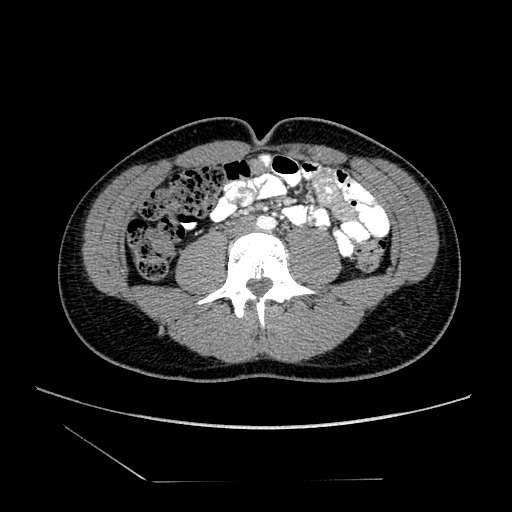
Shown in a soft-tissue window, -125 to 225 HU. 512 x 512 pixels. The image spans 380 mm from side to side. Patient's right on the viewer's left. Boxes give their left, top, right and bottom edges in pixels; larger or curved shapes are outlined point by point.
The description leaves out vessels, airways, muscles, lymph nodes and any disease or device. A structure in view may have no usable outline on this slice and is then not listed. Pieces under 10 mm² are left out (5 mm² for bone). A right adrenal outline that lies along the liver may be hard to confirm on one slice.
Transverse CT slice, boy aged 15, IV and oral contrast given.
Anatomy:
The large intestine is at outline (213, 165) (222, 166) (225, 174) (219, 198) (212, 209) (184, 235) (167, 275) (155, 282) (146, 281) (138, 274) (132, 261) (124, 232) (126, 225) (163, 178) (180, 170); left=355, top=238, right=388, bottom=274. Small intestine at outline (261, 152) (274, 152) (302, 162) (345, 170) (383, 208) (390, 223) (390, 232) (386, 236) (363, 241) (345, 259) (328, 227) (295, 225) (284, 216) (282, 208) (309, 200) (304, 189) (253, 203) (219, 222) (212, 221) (209, 215) (219, 202) (226, 183) (222, 165). Skeleton: outline (251, 234) (278, 239) (285, 251) (290, 275) (295, 282) (309, 290) (307, 293) (281, 301) (266, 299) (263, 302) (262, 320) (258, 316) (257, 304) (273, 284) (262, 274) (246, 282) (246, 287) (253, 297) (245, 302) (241, 316) (236, 314) (233, 303) (228, 297) (202, 301) (225, 283) (231, 247) (241, 238). The outer skin contour is at outline (221, 116) (237, 118) (259, 134) (289, 118) (319, 118) (335, 122) (389, 148) (430, 182) (453, 222) (459, 246) (461, 279) (455, 309) (446, 329) (421, 358) (392, 373) (357, 381) (308, 383) (274, 376) (196, 383) (159, 379) (124, 369) (98, 356) (79, 338) (64, 312) (58, 288) (60, 246) (76, 206) (103, 175) (138, 148) (190, 122).